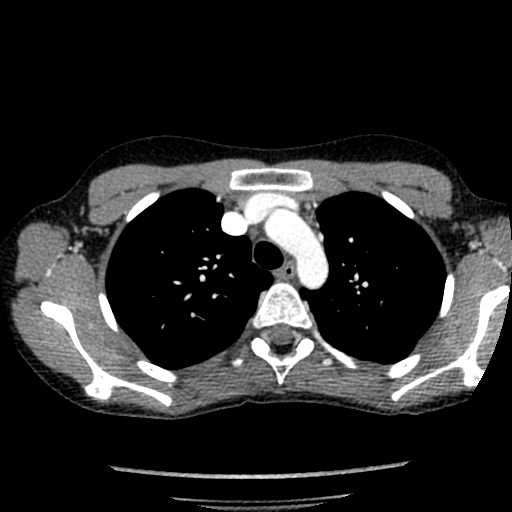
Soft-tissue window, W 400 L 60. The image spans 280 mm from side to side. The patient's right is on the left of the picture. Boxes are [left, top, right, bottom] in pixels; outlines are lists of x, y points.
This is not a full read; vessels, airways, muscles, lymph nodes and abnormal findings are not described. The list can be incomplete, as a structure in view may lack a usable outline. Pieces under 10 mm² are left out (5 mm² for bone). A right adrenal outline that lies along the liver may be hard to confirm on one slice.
CT, axial slice, 12-year-old boy, with intravenous and oral contrast.
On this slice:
| Organ or tissue | Where |
|---|---|
| Spinal canal | outline 277,324 285,324 291,329 292,336 291,340 288,343 279,345 271,340 270,331 |
| Right lung | outline 182,190 200,190 213,197 221,206 219,227 222,232 249,240 251,261 270,274 271,282 259,292 253,312 233,341 205,359 169,368 152,360 119,323 108,299 106,276 114,248 126,227 160,199 with a hole 203,264 208,269 204,271 206,280 200,282 197,267 |
| Left lung | outline 350,193 378,198 413,222 427,236 443,264 445,279 439,307 410,350 395,361 364,359 332,344 320,331 310,304 302,294 303,291 321,289 330,276 330,262 318,210 331,198 with a hole 356,270 360,279 366,279 370,284 362,288 358,296 347,281 |
| Esophagus | [279, 260, 295, 279] |
| Bones | outline 45,301 63,305 69,310 81,346 93,361 106,373 125,382 147,387 165,394 171,399 170,403 166,405 151,395 123,385 112,386 109,396 105,399 90,395 85,387 92,382 93,372 74,345 68,331 41,310 40,306; [99, 294, 117, 330]; [126, 193, 158, 220]; outline 139,361 145,361 166,370 170,372 175,378 172,381 168,382 152,377 139,367; outline 262,168 306,171 310,175 312,185 307,189 296,191 265,188 240,190 230,187 232,172 244,169; outline 255,338 263,340 269,348 268,354 272,357 277,358 280,361 287,357 293,357 296,354 296,348 298,344 304,338 307,338 312,341 313,347 307,355 298,360 288,369 283,377 282,382 280,383 278,381 277,371 265,359 257,355 252,349 251,343; outline 279,283 287,284 296,291 304,306 307,317 311,322 310,326 296,326 283,321 269,325 256,326 254,324 254,319 258,314 265,295 274,285; outline 323,343 348,357 355,367 349,367 346,365 329,351; [383, 192, 413, 217]; outline 413,355 418,355 419,359 409,371 399,377 392,377 389,375 391,368 395,364; outline 503,285 508,287 507,295 493,309 493,312 489,316 487,329 485,331 486,334 483,336 476,350 476,364 482,371 476,383 471,386 466,385 463,379 463,369 459,366 455,366 425,379 394,400 392,398 394,392 420,377 449,365 465,352 476,334 479,317 479,303 482,297 489,291; outline 449,275 452,276 454,281 453,295 450,306 443,316 440,313 444,296 445,284 |
| Skin surface | outline 361,134 410,138 436,149 452,163 470,188 498,202 510,214 510,302 485,369 462,403 445,411 422,415 379,415 309,403 253,403 176,420 119,417 89,411 71,403 50,388 25,361 1,298 1,237 30,210 64,193 103,152 130,140 155,135 186,136 237,146 281,148 |